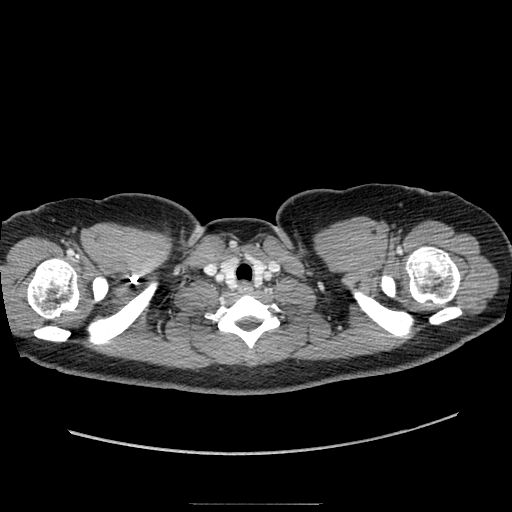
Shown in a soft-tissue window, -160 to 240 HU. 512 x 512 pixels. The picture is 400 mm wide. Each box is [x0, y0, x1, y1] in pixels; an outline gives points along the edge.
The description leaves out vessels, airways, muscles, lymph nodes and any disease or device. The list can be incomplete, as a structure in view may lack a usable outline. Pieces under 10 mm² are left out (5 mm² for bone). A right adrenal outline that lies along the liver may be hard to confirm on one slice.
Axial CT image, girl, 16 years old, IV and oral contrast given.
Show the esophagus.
At [237, 284, 254, 292].
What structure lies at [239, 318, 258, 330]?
Spinal canal.
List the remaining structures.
Skeleton: [27, 259, 79, 317]; [34, 326, 69, 341]; outline 151,284 154,286 154,289 147,304 123,331 109,339 107,343 98,344 94,343 91,340 92,335 89,328 94,322 116,314; [94, 296, 100, 300]; outline 245,295 252,296 262,304 269,306 267,308 269,316 271,318 274,317 279,322 278,326 264,331 252,346 249,346 237,334 221,331 218,327 218,323 220,321 219,319 215,320 206,316 215,314 222,306 227,309 230,308 with a hole 248,315 253,315 264,321 260,326 251,331 244,331 235,325 235,321; [271, 304, 278, 310]; outline 357,292 361,292 365,296 370,297 389,310 404,312 409,315 412,321 407,329 407,332 402,336 396,336 386,329 384,329 370,317 361,307 356,297; [381, 276, 395, 296]; [406, 247, 460, 303]; outline 450,307 458,308 461,311 461,313 455,317 439,323 432,323 430,321 430,318 432,316 445,308
Outer skin contour: outline 363,184 398,184 450,192 478,206 495,220 511,242 510,291 503,316 495,326 453,351 415,367 261,395 197,393 91,379 39,365 25,357 18,348 0,282 1,226 18,212 68,198 96,199 115,194 143,193 172,200 203,222 223,218 269,220 288,198 299,192 319,188 344,189